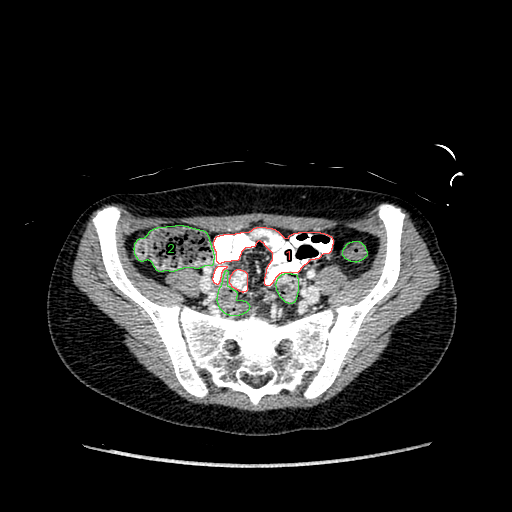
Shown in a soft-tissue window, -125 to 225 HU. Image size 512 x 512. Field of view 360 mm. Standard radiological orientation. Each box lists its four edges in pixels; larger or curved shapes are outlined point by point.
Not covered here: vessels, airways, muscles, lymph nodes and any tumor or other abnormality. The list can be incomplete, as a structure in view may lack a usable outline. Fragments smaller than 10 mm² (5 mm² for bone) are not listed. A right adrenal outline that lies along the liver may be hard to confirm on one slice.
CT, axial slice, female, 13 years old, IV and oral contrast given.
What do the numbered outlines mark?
1: small intestine
2: large intestine
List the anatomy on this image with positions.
Large intestine: outline (175, 225) (188, 226) (207, 233) (214, 254) (212, 265) (199, 268) (184, 267) (174, 271) (158, 271) (149, 260) (140, 261) (137, 259) (133, 249) (137, 239) (143, 238) (154, 228); outline (225, 270) (228, 271) (227, 285) (237, 292) (236, 299) (246, 301) (250, 306) (249, 309) (242, 314) (229, 315) (224, 313) (218, 306) (216, 298); left=275, top=273, right=298, bottom=303; left=342, top=241, right=367, bottom=262; 23.5 cm²
Small intestine: left=212, top=266, right=227, bottom=284; outline (256, 227) (275, 229) (285, 238) (298, 232) (320, 232) (331, 236) (333, 244) (329, 253) (311, 259) (298, 272) (282, 272) (270, 285) (265, 285) (264, 277) (266, 268) (272, 259) (272, 253) (262, 242) (259, 240) (255, 246) (246, 247) (238, 260) (221, 263) (216, 261) (213, 246) (216, 236) (248, 232); left=229, top=269, right=247, bottom=292; 19.9 cm²
Bones: outline (386, 205) (404, 215) (398, 278) (364, 316) (334, 380) (315, 397) (309, 398) (304, 394) (324, 364) (324, 352) (314, 360) (315, 368) (306, 369) (293, 389) (283, 387) (273, 394) (264, 394) (256, 404) (242, 391) (219, 386) (207, 368) (196, 364) (180, 321) (180, 312) (178, 326) (181, 337) (193, 368) (207, 391) (199, 397) (180, 383) (149, 314) (107, 274) (93, 221) (105, 208) (118, 210) (114, 234) (117, 260) (131, 284) (155, 304) (164, 307) (176, 305) (181, 313) (185, 307) (234, 322) (252, 318) (273, 328) (328, 310) (332, 314) (332, 322) (327, 329) (329, 333) (337, 319) (336, 309) (359, 303) (380, 279) (387, 251) (387, 234) (379, 212) with a hole (285, 337) (293, 340) (295, 350) (278, 356) (273, 348) with a hole (228, 338) (239, 344) (238, 354) (228, 355) (222, 351) (221, 345) with a hole (270, 369) (275, 374) (274, 378) (260, 388) (253, 388) (239, 379) (243, 370) (264, 373)
Skin surface: outline (209, 182) (357, 188) (390, 194) (416, 207) (435, 234) (451, 274) (457, 304) (451, 341) (431, 374) (402, 397) (365, 417) (332, 429) (279, 435) (235, 435) (168, 423) (115, 403) (80, 382) (59, 357) (50, 337) (46, 315) (50, 277) (72, 227) (87, 208) (106, 196) (159, 192)